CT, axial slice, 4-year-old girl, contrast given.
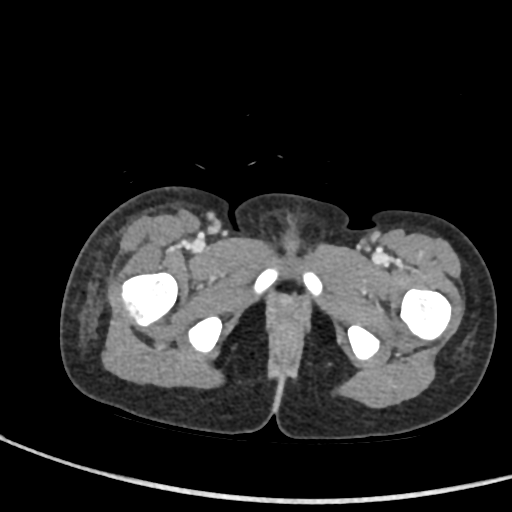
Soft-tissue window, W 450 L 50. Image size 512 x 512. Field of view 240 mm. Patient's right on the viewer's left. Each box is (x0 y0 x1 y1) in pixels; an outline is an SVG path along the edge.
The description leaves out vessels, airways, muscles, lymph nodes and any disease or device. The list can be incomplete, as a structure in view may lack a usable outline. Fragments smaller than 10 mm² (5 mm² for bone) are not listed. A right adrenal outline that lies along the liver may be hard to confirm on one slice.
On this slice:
Rectum: outline M283 319H289L293 321L297 329V342L295 350L292 358L286 363H283L278 359L275 346L276 327L278 323Z; 1.8 cm². Right proximal femur: outline M159 273L169 274L173 278L176 285V296L173 303L163 314L150 323L142 325L134 319L126 308L122 296V287L126 281L136 276Z; 4.7 cm². Left proximal femur at outline M410 290L436 292L443 296L448 302L450 308L449 317L444 327L436 336L425 338L416 334L408 327L401 316L402 301L406 293Z; 4.2 cm². Other bones at outline M212 316L220 320L221 330L214 346L209 351L202 352L197 350L192 345L189 340L188 333L190 329L196 324Z; (254 269 277 293); (303 272 321 295); outline M353 325H358L363 328L375 337L379 342L377 351L367 359H360L353 352L348 337V329Z. The skin surface is at outline M168 186L197 188L230 202L270 193L296 194L327 202L358 223L391 210L422 212L450 223L476 248L489 272L495 294V339L477 387L455 411L426 427L395 435L333 440L297 439L273 428L242 434L193 431L144 419L92 399L72 382L60 351V313L70 272L86 240L109 213L137 194Z.